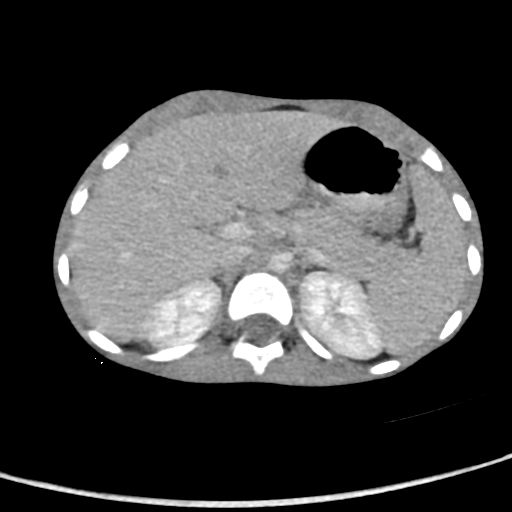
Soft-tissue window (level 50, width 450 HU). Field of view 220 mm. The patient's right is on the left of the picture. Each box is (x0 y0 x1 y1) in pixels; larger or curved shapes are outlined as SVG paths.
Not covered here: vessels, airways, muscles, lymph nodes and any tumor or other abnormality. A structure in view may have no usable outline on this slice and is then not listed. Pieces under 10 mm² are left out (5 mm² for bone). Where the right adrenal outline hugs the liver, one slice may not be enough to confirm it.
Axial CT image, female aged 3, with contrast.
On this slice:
- Vertebral canal: outline M257 315L265 316L272 320L275 324L276 337L269 344H252L248 342L242 334L241 329L243 324L249 318Z
- Liver: outline M280 111L315 113L347 123L320 131L305 145L297 160L301 191L296 199L276 212L277 222L258 223L239 205L227 219L200 226V231L211 236L242 240L243 243L229 247L204 276L177 285L160 296L144 313L137 335L130 340L119 341L95 329L78 302L70 264V243L76 223L97 183L141 141L177 120L209 114Z; area 60.0 cm²
- Spleen: outline M412 163L424 167L440 183L461 220L465 246L464 283L457 303L426 340L406 353L391 354L384 346L367 286L410 263L421 251L423 236L416 228L417 208L408 178V167Z; area 18.7 cm²
- Stomach: outline M342 125L364 127L399 150L407 178L405 211L371 215L355 222L305 181L300 171L302 152L316 136Z; area 14.3 cm²
- Pancreas: outline M301 208L331 210L341 216L369 243L411 249L415 254L405 263L368 280L335 271L328 266L323 252L318 247L302 243L300 238L302 226L289 214L291 210Z; area 8.2 cm²
- Large bowel: outline M372 216L399 217L402 220V225L397 233L401 241L396 245H388L375 244L367 240L361 233V225L367 218Z; area 2.0 cm²
- Right adrenal: (209 269 221 276)
- Left adrenal: (299 260 312 270)
- Right kidney: outline M197 280L213 282L218 286L221 294L217 313L208 328L195 339L173 347H159L144 341L139 335V330L150 308L170 291Z; area 7.1 cm²
- Left kidney: outline M312 272L346 276L362 287L381 337V349L377 354L369 358L343 355L310 329L300 307L299 288L302 279Z; area 9.6 cm²
- Bone: (57 254 68 284); (71 188 87 214); (88 330 120 353); (102 143 128 169); (147 342 196 360); outline M253 273L269 274L275 277L286 289L291 301L292 311L291 317L286 324L281 323L265 312L251 313L238 319H233L230 316L228 310L229 303L237 284L245 276Z; outline M244 333L248 336L245 340L251 345L259 348H262L274 342L280 343L283 351L282 354L272 358L266 364L261 373H257L251 363L246 359L235 357L233 355V344Z; (300 330 331 358); (370 360 399 374); (421 148 442 170); (439 310 461 339); (452 194 471 220); (467 245 480 274)
- Body surface (skin): outline M205 89L283 98L362 101L392 113L433 144L469 192L481 229V288L460 329L440 347L395 374L332 386L184 382L126 367L92 348L66 315L54 281V243L65 203L92 160L133 121L170 98Z